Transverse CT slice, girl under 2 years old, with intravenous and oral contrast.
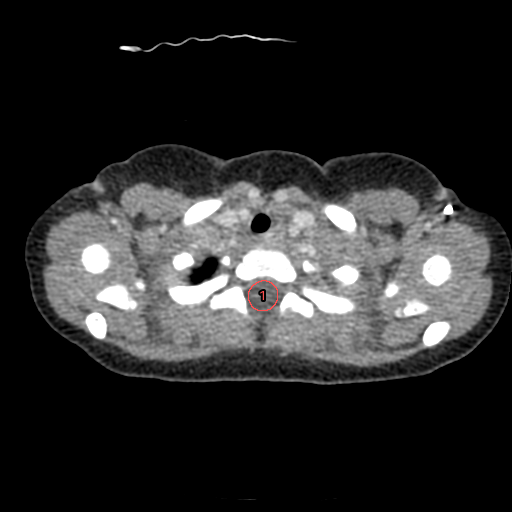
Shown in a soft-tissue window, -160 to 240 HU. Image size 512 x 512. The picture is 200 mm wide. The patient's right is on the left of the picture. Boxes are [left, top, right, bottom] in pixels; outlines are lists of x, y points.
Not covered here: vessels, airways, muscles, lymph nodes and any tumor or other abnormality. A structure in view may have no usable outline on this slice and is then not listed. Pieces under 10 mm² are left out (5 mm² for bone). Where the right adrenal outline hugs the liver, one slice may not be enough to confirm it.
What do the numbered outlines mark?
1: spinal canal
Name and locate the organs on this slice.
The spinal canal is at [248, 280, 277, 310]. Esophagus: [265, 225, 285, 240]. Bones at [82, 244, 109, 273]; [85, 312, 106, 338]; [96, 285, 136, 309]; outline 221,275 227,276 225,284 213,291 205,299 198,303 181,304 173,299 170,295 169,289 171,287 182,285 197,286; [173, 252, 193, 269]; [184, 200, 221, 225]; [210, 286, 246, 314]; [236, 249, 295, 282]; [280, 292, 313, 317]; outline 305,287 320,292 324,292 333,296 345,298 353,305 353,307 350,310 343,313 326,312 320,309 303,293 303,289; [324, 205, 355, 232]; [332, 265, 358, 285]; [403, 301, 427, 315]; [423, 255, 450, 285]; [423, 322, 449, 345]. The skin surface is at outline 162,144 186,145 220,155 284,150 317,158 361,152 387,152 410,158 430,170 461,198 510,230 511,272 507,300 510,300 510,305 487,336 470,352 429,373 402,379 350,384 174,382 132,377 107,369 55,331 40,313 28,279 26,242 36,219 65,192 123,158.